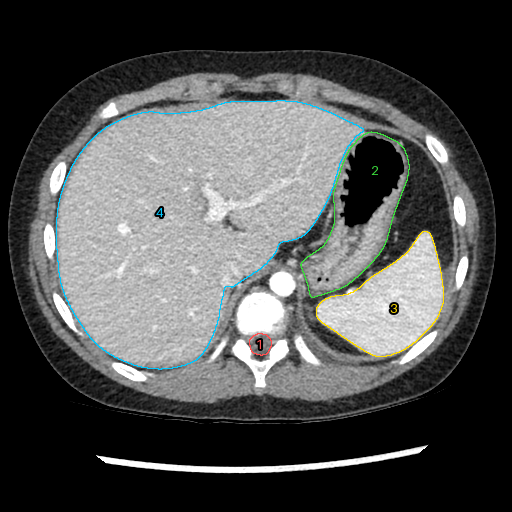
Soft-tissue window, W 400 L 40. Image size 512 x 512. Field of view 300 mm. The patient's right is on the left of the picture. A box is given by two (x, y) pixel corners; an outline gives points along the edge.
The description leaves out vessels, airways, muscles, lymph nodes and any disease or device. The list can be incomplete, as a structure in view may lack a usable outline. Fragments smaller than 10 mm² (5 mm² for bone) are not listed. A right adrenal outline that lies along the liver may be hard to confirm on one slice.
Pediatric CT, axial slice, boy, 10 years old, contrast-enhanced.
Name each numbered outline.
1: vertebral canal
2: stomach
3: spleen
4: liver
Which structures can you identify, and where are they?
The vertebral canal is at (249, 333)-(271, 355). Liver: outline (276, 100) (310, 104) (363, 128) (347, 147) (330, 195) (313, 225) (301, 237) (281, 242) (260, 269) (234, 286) (224, 288) (215, 330) (196, 360) (172, 368) (147, 368) (118, 359) (103, 350) (74, 315) (58, 272) (58, 202) (79, 153) (106, 126) (133, 114) (148, 111) (179, 113) (230, 101). The spleen is at outline (422, 231) (430, 233) (435, 246) (443, 303) (435, 321) (415, 342) (391, 355) (375, 356) (317, 318) (316, 307) (322, 300) (358, 288) (403, 255). The stomach is at outline (371, 131) (397, 141) (404, 148) (409, 164) (407, 180) (387, 239) (374, 260) (351, 282) (311, 297) (300, 264) (328, 238) (334, 223) (333, 191) (344, 158) (356, 140). Right adrenal: (222, 288)-(231, 310). Left adrenal: outline (302, 281) (305, 287) (307, 304) (315, 316) (315, 321) (309, 318) (306, 310). Bone at (43, 224)-(55, 257); (50, 162)-(65, 192); outline (55, 293) (63, 300) (70, 311) (76, 331) (68, 325) (58, 311) (53, 299) (53, 295); (102, 103)-(117, 117); outline (114, 363) (122, 363) (137, 370) (145, 376) (145, 379) (141, 381) (135, 381) (122, 375) (114, 369) (112, 366) (112, 364); (212, 341)-(225, 358); outline (240, 339) (243, 340) (250, 349) (250, 358) (259, 362) (269, 359) (270, 350) (279, 340) (285, 340) (286, 342) (288, 348) (287, 352) (283, 357) (277, 360) (268, 369) (264, 376) (265, 385) (263, 387) (256, 386) (256, 378) (253, 371) (243, 360) (240, 359) (234, 353) (232, 349) (236, 342); (237, 292)-(284, 333); (296, 337)-(318, 364); outline (434, 331) (436, 333) (435, 337) (424, 350) (410, 360) (400, 363) (402, 358) (416, 343); outline (427, 136) (436, 139) (445, 150) (447, 159) (444, 162) (438, 161) (428, 148) (426, 143); (453, 197)-(465, 225); (455, 257)-(467, 287). Body surface (skin): outline (175, 50) (327, 50) (364, 56) (416, 79) (454, 113) (473, 142) (489, 180) (495, 211) (495, 256) (487, 297) (473, 337) (456, 366) (435, 388) (399, 405) (340, 419) (230, 423) (119, 411) (84, 396) (53, 368) (26, 322) (10, 266) (8, 213) (18, 168) (42, 119) (72, 87) (112, 64).